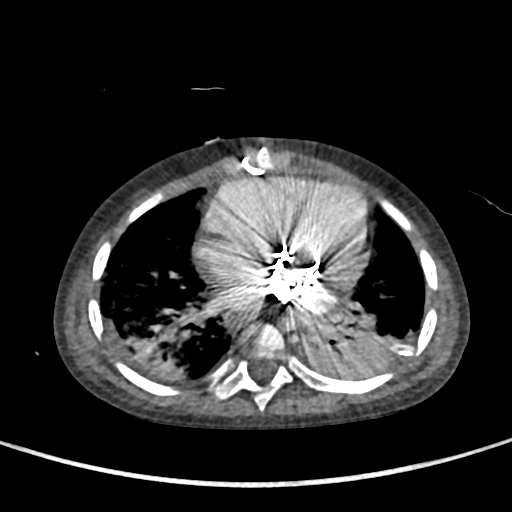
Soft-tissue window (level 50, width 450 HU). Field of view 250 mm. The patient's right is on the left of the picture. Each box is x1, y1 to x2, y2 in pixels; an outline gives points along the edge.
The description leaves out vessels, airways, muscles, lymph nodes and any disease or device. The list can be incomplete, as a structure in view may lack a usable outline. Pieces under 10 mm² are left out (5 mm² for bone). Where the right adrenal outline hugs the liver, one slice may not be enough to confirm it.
Transverse CT slice, male, 2 years old, with contrast.
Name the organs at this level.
Right lung, heart, esophagus, spinal canal and left lung.
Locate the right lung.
Outline [198, 188, 203, 190, 203, 195, 190, 254, 204, 284, 202, 299, 181, 309, 162, 309, 142, 334, 121, 335, 102, 313, 100, 305, 102, 280, 112, 249, 128, 226, 147, 211]; outline [210, 319, 216, 319, 219, 322, 230, 336, 231, 342, 227, 351, 206, 373, 193, 378, 182, 365, 178, 364, 176, 354, 181, 346, 196, 334, 198, 329, 203, 328]; 28.8 cm².
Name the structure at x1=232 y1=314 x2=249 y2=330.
Esophagus.
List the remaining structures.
Heart: outline [248, 176, 334, 182, 360, 190, 366, 196, 371, 246, 365, 267, 347, 295, 313, 321, 299, 323, 233, 303, 212, 291, 196, 268, 193, 254, 195, 238, 214, 194, 228, 180]; 49.9 cm²
Spinal canal: x1=248 y1=359 x2=275 y2=382
Left lung: outline [377, 212, 386, 215, 407, 238, 423, 277, 423, 310, 419, 324, 400, 337, 382, 332, 376, 315, 367, 311, 354, 297, 358, 283, 376, 254, 374, 236]; 13.0 cm²
Bones: x1=88 y1=300 x2=102 y2=337; x1=93 y1=243 x2=109 y2=279; outline [118, 363, 124, 365, 142, 377, 162, 386, 166, 386, 176, 391, 177, 393, 172, 395, 158, 395, 136, 385, 119, 370, 117, 366]; outline [157, 194, 160, 194, 161, 198, 154, 205, 135, 219, 131, 221, 129, 220, 130, 214, 136, 208]; x1=213 y1=360 x2=230 y2=382; outline [241, 362, 246, 363, 247, 374, 261, 389, 254, 391, 246, 388, 240, 388, 224, 398, 219, 397, 216, 394, 216, 388, 218, 386, 221, 386, 224, 383, 224, 381, 236, 371]; outline [281, 366, 291, 377, 291, 380, 283, 382, 265, 402, 263, 408, 260, 409, 255, 398, 260, 394, 270, 391, 273, 388, 271, 382]; x1=259 y1=325 x2=282 y2=349; outline [293, 357, 308, 369, 320, 375, 338, 380, 359, 381, 384, 374, 391, 374, 391, 376, 382, 384, 362, 393, 324, 391, 310, 386, 290, 367, 290, 359]; x1=382 y1=202 x2=410 y2=229; outline [430, 310, 433, 310, 436, 314, 435, 326, 424, 348, 418, 354, 416, 354, 418, 350, 418, 338, 425, 318]; outline [422, 250, 424, 250, 429, 255, 435, 265, 437, 276, 437, 287, 435, 289, 428, 284, 426, 279, 420, 259, 420, 252]
Skin surface: outline [240, 136, 301, 138, 358, 154, 398, 178, 435, 217, 463, 279, 469, 307, 469, 333, 451, 376, 430, 397, 390, 415, 350, 423, 293, 429, 208, 429, 167, 425, 129, 415, 91, 393, 70, 372, 54, 336, 54, 303, 66, 261, 90, 217, 115, 190, 149, 166, 218, 138]